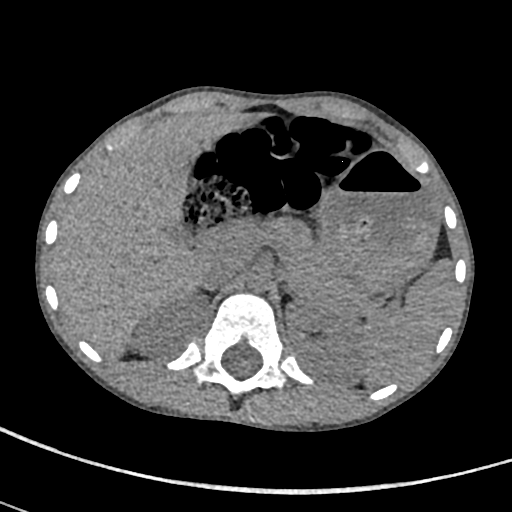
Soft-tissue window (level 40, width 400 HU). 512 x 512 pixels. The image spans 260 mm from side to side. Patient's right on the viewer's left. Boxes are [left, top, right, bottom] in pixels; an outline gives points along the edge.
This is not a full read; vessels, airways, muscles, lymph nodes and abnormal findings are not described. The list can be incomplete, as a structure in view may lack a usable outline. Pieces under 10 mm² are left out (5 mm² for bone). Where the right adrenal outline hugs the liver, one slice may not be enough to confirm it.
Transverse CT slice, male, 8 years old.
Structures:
- Spinal canal: outline 235,345 251,346 258,351 261,358 261,364 259,368 252,374 246,376 237,376 227,371 223,366 222,355 229,347
- Liver: outline 180,113 260,113 265,117 203,139 195,147 183,181 177,223 195,263 197,284 192,291 168,299 139,319 130,329 126,352 119,359 110,359 76,332 62,309 54,275 60,223 82,178 101,156 129,144 158,121
- Spleen: outline 442,258 451,261 452,293 447,316 433,345 424,358 403,376 376,389 365,389 364,326 396,313 403,306 410,287
- Stomach: outline 373,149 393,152 420,177 435,200 440,219 437,242 427,266 403,285 380,294 368,293 343,275 320,237 321,207 325,196 351,164
- Pancreas: outline 284,217 304,224 327,259 352,286 374,297 400,289 403,292 401,305 384,317 358,323 326,305 295,294 277,253 271,248 261,249 240,268 228,262 225,247 231,236 253,224
- Duodenum: outline 242,221 248,222 248,224 235,230 225,240 222,247 223,257 235,274 227,282 216,289 206,289 202,287 200,285 200,277 194,254 195,250 205,238 218,228 231,222
- Small intestine: outline 276,114 283,115 285,117 285,127 293,144 293,148 287,154 282,156 278,156 271,151 273,146 273,137 270,132 262,125 254,123
- Large intestine: outline 300,113 355,126 370,133 375,143 341,171 314,211 229,220 210,231 195,247 190,247 180,228 180,210 186,178 197,148 214,137 254,124 271,135 270,151 279,158 286,156 294,148 286,123 292,114
- Right kidney: outline 191,294 201,294 208,301 206,315 193,335 175,349 156,357 145,357 131,349 132,333 142,320 173,300
- Left kidney: outline 296,300 323,306 360,329 363,374 356,385 349,388 332,385 312,373 302,362 290,341 284,319 286,304
- Bones: [45, 221, 56, 243]; [45, 286, 57, 308]; [64, 173, 79, 193]; [79, 341, 100, 361]; outline 191,343 194,343 196,345 200,359 181,369 172,369 168,367 168,364 176,360; outline 239,294 255,296 271,309 281,344 277,361 277,368 284,380 281,386 256,386 233,392 218,382 199,381 195,370 205,361 205,339 222,304 228,298 with a hole 235,342 251,344 263,357 262,368 242,382 235,380 220,365 222,352; outline 288,357 292,357 295,360 299,369 311,380 311,383 304,383 295,379 281,367 282,363; [371, 384, 396, 399]; [417, 162, 427, 172]; [437, 328, 451, 352]; [445, 207, 456, 228]; [455, 260, 465, 281]
- Skin surface: outline 196,86 267,94 348,94 394,118 432,154 447,178 465,219 473,252 473,286 467,318 455,349 435,377 409,399 361,425 321,433 287,433 234,423 172,417 145,411 110,393 85,373 59,344 42,313 35,275 36,236 52,189 70,163 116,121 164,95